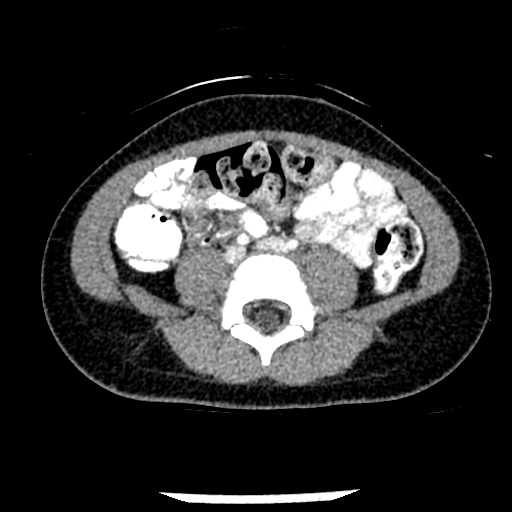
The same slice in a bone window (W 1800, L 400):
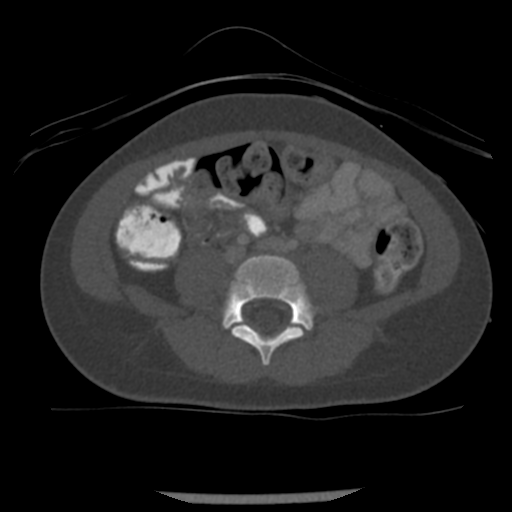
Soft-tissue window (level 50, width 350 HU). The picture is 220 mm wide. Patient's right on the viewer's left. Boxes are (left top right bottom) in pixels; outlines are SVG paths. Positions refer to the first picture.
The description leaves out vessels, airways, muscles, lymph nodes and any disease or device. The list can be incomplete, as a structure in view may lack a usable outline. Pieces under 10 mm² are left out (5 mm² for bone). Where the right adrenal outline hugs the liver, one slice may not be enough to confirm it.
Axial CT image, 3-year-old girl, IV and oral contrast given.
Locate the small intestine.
Outline M187 156L194 157L184 190L189 195L205 202L220 193L240 201L271 224V234L253 240L241 232L221 245L188 246L184 224L177 211L132 195L135 185L149 170Z; outline M342 161L361 164L380 173L395 187L396 195L409 211L407 215L392 217L376 228L371 248L374 263L366 269L357 268L331 247L304 243L292 234V227L298 221L292 215L302 194L328 181Z.
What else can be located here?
Large intestine: outline M138 199L170 213L181 228L183 241L180 254L174 264L163 271H138L126 263L114 247L113 226L116 218L128 203Z; outline M251 140H267L281 151L290 144L302 146L326 154L335 162L334 170L327 179L309 186L299 195L284 222L270 221L249 204L219 191L202 200L186 190L199 155Z; outline M404 216L412 218L418 226L423 237L424 252L419 262L404 275L392 294L379 296L373 289L375 237L381 225Z
Bones: outline M262 254L282 256L294 264L315 311L312 327L305 329L302 336L279 345L266 365L252 345L233 336L222 325V311L237 270L250 257Z with a hole M261 297L279 299L291 308L290 323L271 337H264L247 325L241 313L245 303Z
Skin surface: outline M241 92L312 95L351 110L440 178L463 206L478 231L487 257L491 282L490 308L483 331L471 351L441 380L415 394L384 402L309 409L225 410L123 397L89 379L63 352L44 312L41 269L48 236L67 200L100 164L167 114L204 98Z